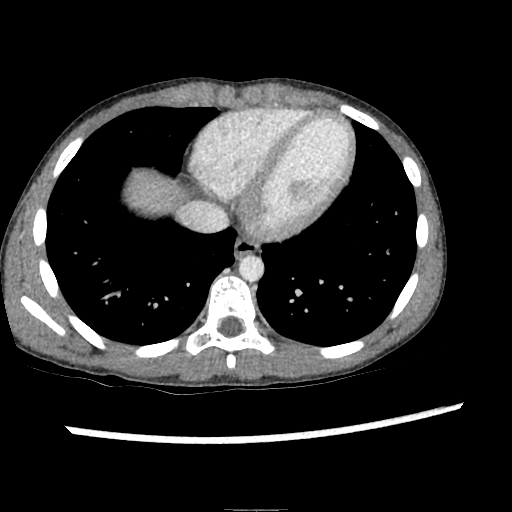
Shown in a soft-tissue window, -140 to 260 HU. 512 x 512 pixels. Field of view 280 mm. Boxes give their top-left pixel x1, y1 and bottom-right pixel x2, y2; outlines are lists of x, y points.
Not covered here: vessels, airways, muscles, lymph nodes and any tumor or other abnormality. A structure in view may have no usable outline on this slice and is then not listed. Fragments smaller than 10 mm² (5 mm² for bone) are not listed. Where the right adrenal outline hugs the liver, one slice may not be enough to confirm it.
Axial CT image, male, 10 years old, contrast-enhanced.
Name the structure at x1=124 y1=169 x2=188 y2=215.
Liver.
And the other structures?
Right lung: outline [155, 106, 214, 108, 217, 112, 187, 142, 175, 174, 161, 169, 159, 165, 130, 165, 117, 188, 115, 202, 128, 217, 140, 222, 170, 220, 198, 234, 215, 234, 230, 228, 235, 232, 235, 240, 233, 262, 209, 284, 205, 302, 195, 318, 174, 337, 141, 345, 101, 335, 70, 306, 48, 260, 46, 212, 60, 175, 99, 128, 127, 112] with a hole [117, 289, 122, 291, 119, 299, 112, 296, 107, 305, 100, 299]; 81.1 cm²
Heart: outline [258, 108, 332, 111, 350, 123, 354, 135, 354, 158, 347, 181, 311, 223, 289, 237, 273, 241, 246, 235, 235, 215, 206, 194, 187, 168, 194, 142, 214, 118, 230, 111]; 49.9 cm²
Spinal canal: x1=220 y1=316 x2=242 y2=338
Esophagus: x1=235 y1=239 x2=259 y2=256; 1.1 cm²
Left lung: outline [354, 122, 374, 130, 387, 143, 399, 159, 413, 189, 417, 217, 415, 258, 405, 284, 376, 327, 344, 343, 315, 345, 279, 333, 260, 310, 256, 293, 266, 270, 262, 248, 265, 244, 281, 244, 309, 228, 349, 184, 356, 161]; 62.0 cm²
Bones: outline [23, 296, 29, 298, 40, 306, 58, 325, 63, 328, 64, 333, 60, 335, 44, 322, 31, 314, 21, 302, 21, 298]; x1=33 y1=209 x2=46 y2=245; x1=39 y1=260 x2=57 y2=297; outline [78, 138, 81, 140, 81, 142, 76, 152, 60, 172, 54, 176, 53, 171, 60, 154, 71, 142]; outline [70, 316, 76, 317, 94, 331, 101, 338, 104, 347, 100, 348, 90, 343, 83, 337, 71, 323, 69, 319]; x1=136 y1=340 x2=177 y2=357; outline [228, 276, 235, 276, 241, 280, 250, 291, 255, 312, 254, 326, 273, 347, 269, 353, 265, 354, 255, 348, 230, 351, 217, 346, 208, 346, 194, 355, 186, 349, 188, 337, 206, 322, 213, 285, 220, 278] with a hole [226, 315, 241, 318, 246, 330, 230, 338, 220, 334, 216, 330, 218, 320]; x1=226 y1=354 x2=235 y2=368; x1=321 y1=341 x2=363 y2=358; outline [343, 105, 349, 106, 372, 118, 376, 122, 378, 126, 377, 128, 376, 129, 370, 127, 344, 113, 341, 110, 341, 107]; outline [414, 274, 417, 275, 418, 280, 413, 293, 402, 310, 397, 315, 392, 317, 391, 315, 393, 313, 395, 304, 402, 290, 409, 279]; x1=403 y1=157 x2=420 y2=186; x1=416 y1=214 x2=428 y2=247
Skin surface: outline [178, 78, 234, 81, 289, 78, 312, 82, 362, 100, 403, 131, 419, 152, 431, 177, 441, 210, 446, 248, 445, 281, 439, 303, 416, 335, 375, 363, 353, 373, 253, 389, 166, 387, 92, 375, 53, 365, 20, 347, 1, 300, 0, 243, 1, 233, 34, 170, 60, 134, 92, 106, 140, 86]